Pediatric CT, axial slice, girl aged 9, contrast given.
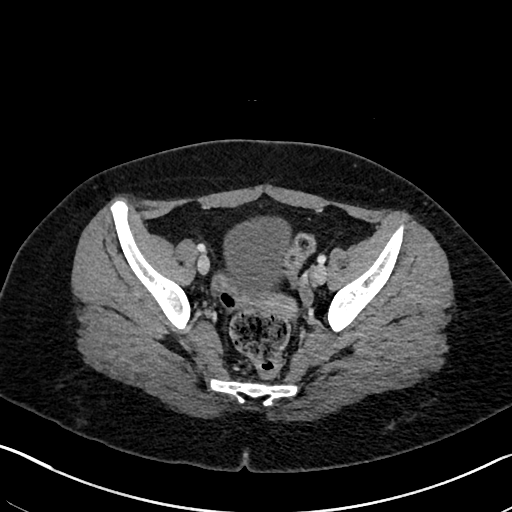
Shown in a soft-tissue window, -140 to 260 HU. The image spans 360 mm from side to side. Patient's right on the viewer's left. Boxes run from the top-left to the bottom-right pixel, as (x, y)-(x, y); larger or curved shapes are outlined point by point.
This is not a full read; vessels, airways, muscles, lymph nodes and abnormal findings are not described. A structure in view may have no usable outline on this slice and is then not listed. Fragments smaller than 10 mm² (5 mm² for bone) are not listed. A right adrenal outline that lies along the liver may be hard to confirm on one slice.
On this slice:
Large intestine: (220, 291)-(242, 315); outline (300, 231) (307, 232) (314, 237) (316, 242) (316, 250) (310, 253) (304, 259) (297, 273) (297, 285) (291, 289) (289, 286) (289, 280) (284, 272) (284, 255) (293, 239)
Urinary bladder: outline (254, 216) (274, 216) (285, 220) (290, 226) (291, 236) (282, 255) (282, 273) (279, 282) (265, 293) (251, 298) (230, 279) (225, 264) (223, 243) (227, 233) (235, 225)
Rectum: outline (246, 309) (273, 312) (283, 317) (290, 326) (290, 335) (281, 353) (279, 370) (270, 379) (260, 378) (254, 363) (240, 353) (230, 339) (229, 326) (232, 318) (237, 312)
Uterus and cervix: outline (269, 292) (280, 293) (292, 298) (297, 304) (297, 315) (292, 320) (290, 320) (283, 315) (269, 309) (255, 307) (245, 308) (240, 299) (241, 296) (245, 296) (252, 300) (255, 300)
Gonads (ovaries): (211, 274)-(223, 295); (299, 285)-(313, 308)
Skeleton: outline (117, 201) (122, 201) (127, 206) (128, 225) (135, 244) (144, 259) (158, 273) (177, 284) (185, 294) (190, 311) (183, 328) (176, 327) (168, 319) (156, 299) (128, 263) (120, 244) (111, 210) (113, 204); outline (212, 380) (219, 380) (224, 382) (237, 382) (241, 384) (259, 384) (265, 386) (294, 386) (296, 388) (296, 391) (292, 395) (283, 395) (275, 397) (271, 400) (270, 404) (265, 405) (264, 402) (271, 396) (269, 393) (252, 396) (243, 391) (238, 390) (235, 392) (235, 394) (218, 391) (212, 388); outline (401, 226) (403, 228) (402, 241) (389, 277) (356, 316) (345, 327) (335, 331) (328, 321) (328, 311) (334, 296) (373, 265) (390, 238)
Outer skin contour: outline (227, 139) (306, 142) (352, 152) (405, 178) (448, 212) (511, 279) (511, 408) (448, 439) (391, 459) (317, 473) (262, 475) (249, 471) (222, 473) (132, 457) (78, 437) (1, 399) (1, 282) (30, 233) (77, 186) (104, 170) (172, 148)